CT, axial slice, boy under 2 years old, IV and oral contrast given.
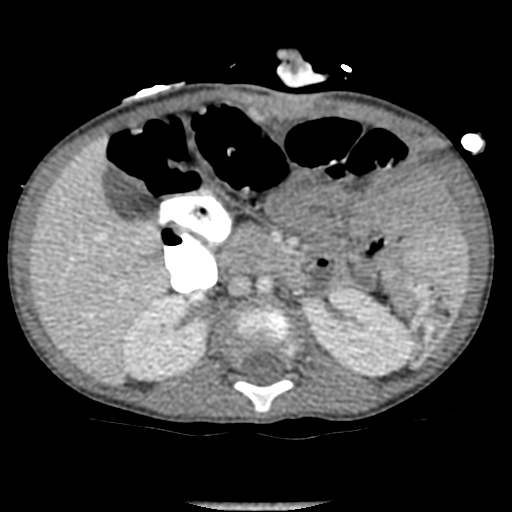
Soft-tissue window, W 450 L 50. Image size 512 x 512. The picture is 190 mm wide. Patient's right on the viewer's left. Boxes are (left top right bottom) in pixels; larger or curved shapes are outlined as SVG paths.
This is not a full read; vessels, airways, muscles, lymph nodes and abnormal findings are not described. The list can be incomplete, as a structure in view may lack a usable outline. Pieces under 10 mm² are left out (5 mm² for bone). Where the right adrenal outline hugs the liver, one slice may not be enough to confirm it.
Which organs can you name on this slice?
Liver, gallbladder, large bowel, right kidney, small bowel, duodenum, vertebral canal, left kidney and spleen.
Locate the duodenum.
Outline M247 223L260 228L304 268L308 281L300 294L295 293L268 273H236L223 268L219 261L222 247L239 227Z.
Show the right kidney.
Outline M172 294H179L185 300V315L188 318L202 317L208 320L210 328L205 351L190 370L179 376L155 381L132 377L122 366L124 336L135 318L148 305Z.
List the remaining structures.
- Liver: outline M98 139L102 141L100 188L104 200L120 222L147 223L154 228L169 286L166 292L144 305L126 326L119 343V358L126 381L118 386L92 379L57 348L40 319L29 282L32 231L40 203L67 162L88 143Z
- Gallbladder: (102 165 158 222)
- Large bowel: outline M217 101L235 102L255 116L275 137L288 158L291 167L288 176L256 204L250 205L216 185L192 193L158 198L106 159L105 144L113 130Z; outline M408 271L425 275L439 282L446 290L456 311V316L446 333L426 359L414 370L409 366L416 345L410 323L419 302L398 279Z
- Small bowel: outline M211 190H218L241 217L215 251L216 283L198 291L177 292L170 282L158 233L160 203L167 198Z; outline M320 115L358 119L400 136L415 150L458 207L456 223L436 227L408 241L400 251L395 272L379 274L372 291L348 284H334L323 292L317 291L308 262L309 242L261 218L264 202L295 171L283 145V132L298 121Z
- Vertebral canal: (241 350 280 384)
- Left kidney: outline M338 287L366 294L409 330L413 349L403 365L382 375L359 374L340 364L319 343L307 321L302 301L316 297L326 303L329 291Z
- Spleen: outline M452 226H456L461 231L469 254L468 282L465 296L459 308L456 307L448 290L438 279L411 268L403 261L404 252L412 242Z
- Bone: outline M282 380L290 381L292 383V386L276 395L270 401V404L265 411L256 410L253 401L234 386L237 382L243 381L257 387H267Z
- Body surface (skin): outline M286 56L303 60L334 88L370 95L419 115L450 138L465 155L485 199L493 235V275L489 298L471 340L444 372L415 395L386 411L354 421L303 419L255 425L173 423L122 411L76 391L58 378L29 344L18 322L8 286L5 245L16 203L29 176L66 135L140 91L175 83L264 82Z